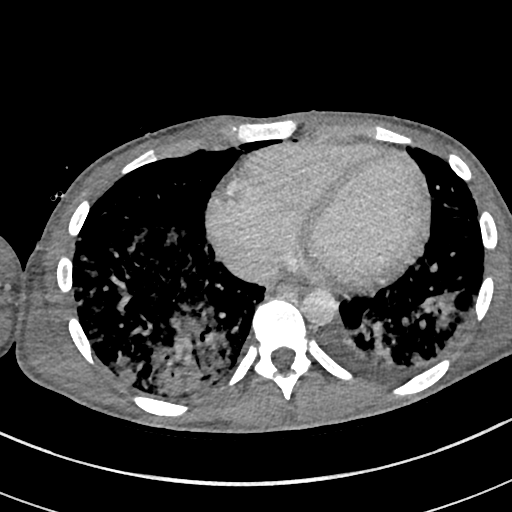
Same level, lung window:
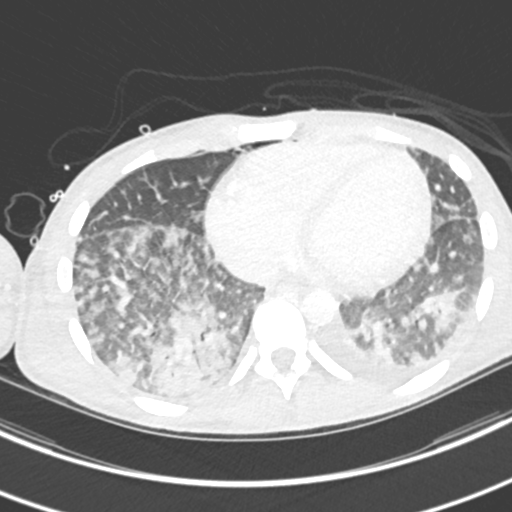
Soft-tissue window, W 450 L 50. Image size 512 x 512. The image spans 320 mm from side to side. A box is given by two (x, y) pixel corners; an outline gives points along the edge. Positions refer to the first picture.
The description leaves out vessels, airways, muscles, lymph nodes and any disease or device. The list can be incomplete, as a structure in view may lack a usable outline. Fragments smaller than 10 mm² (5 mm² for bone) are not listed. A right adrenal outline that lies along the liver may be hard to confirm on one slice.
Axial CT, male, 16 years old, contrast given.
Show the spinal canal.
At (272, 347)-(293, 368).
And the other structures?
- Right lung: outline (264, 141) (263, 146) (238, 156) (210, 192) (203, 212) (205, 249) (209, 245) (213, 259) (232, 275) (264, 289) (262, 298) (253, 301) (253, 315) (245, 338) (237, 341) (233, 338) (238, 334) (237, 325) (225, 329) (219, 324) (226, 313) (216, 312) (205, 296) (195, 301) (188, 298) (177, 304) (168, 319) (173, 330) (170, 343) (166, 343) (162, 335) (155, 341) (149, 338) (145, 343) (149, 350) (146, 357) (132, 357) (119, 350) (113, 360) (102, 361) (92, 346) (96, 340) (84, 332) (80, 322) (78, 308) (82, 301) (74, 295) (82, 288) (72, 279) (76, 243) (81, 238) (79, 234) (91, 207) (118, 180) (146, 164) (166, 158) (181, 158) (201, 150) (218, 152) with a hole (171, 231) (178, 235) (175, 242) (167, 241) with a hole (133, 243) (135, 249) (129, 255) (126, 248) with a hole (112, 274) (126, 283) (132, 295) (122, 313) (115, 306) (120, 296) (109, 279) with a hole (148, 321) (153, 329) (146, 338) (139, 334) (130, 335) (135, 327) (141, 325) (144, 328); 93.6 cm²
- Heart: outline (284, 144) (382, 145) (404, 152) (417, 165) (428, 193) (428, 238) (422, 252) (401, 275) (376, 289) (345, 292) (283, 278) (264, 283) (249, 281) (236, 275) (218, 259) (205, 222) (206, 209) (215, 189) (249, 154); 109.0 cm²
- Esophagus: (271, 281)-(303, 300); 2.0 cm²
- Left lung: outline (409, 148) (419, 148) (441, 158) (467, 185) (477, 208) (484, 255) (481, 283) (467, 309) (458, 309) (454, 303) (455, 295) (447, 291) (427, 297) (420, 305) (424, 313) (435, 318) (439, 328) (451, 330) (451, 335) (434, 356) (425, 359) (416, 355) (404, 364) (392, 358) (390, 348) (383, 341) (384, 330) (380, 321) (364, 320) (350, 329) (342, 321) (339, 307) (343, 301) (356, 296) (373, 296) (401, 276) (424, 252) (430, 235) (431, 197) (426, 178) (409, 154); (355, 334)-(372, 349); 50.1 cm²
- Bones: (57, 257)-(71, 291); outline (84, 201) (87, 202) (89, 207) (87, 214) (78, 232) (72, 235) (68, 229) (69, 222) (78, 206); outline (73, 318) (80, 325) (89, 343) (92, 362) (88, 361) (83, 356) (72, 339) (68, 327) (70, 320); outline (150, 150) (153, 151) (153, 155) (155, 157) (154, 160) (148, 161) (124, 173) (122, 171) (128, 164); (134, 397)-(186, 416); outline (251, 346) (254, 347) (256, 350) (256, 354) (253, 361) (244, 375) (236, 382) (230, 384) (232, 377); (238, 120)-(295, 141); outline (274, 299) (291, 304) (300, 313) (305, 328) (304, 338) (307, 341) (305, 355) (310, 361) (307, 369) (297, 378) (288, 399) (285, 398) (281, 388) (272, 378) (264, 377) (255, 369) (260, 360) (258, 350) (260, 342) (253, 327) (254, 316) (261, 305) with a hole (283, 345) (290, 347) (296, 353) (291, 365) (296, 372) (287, 377) (280, 375) (274, 377) (273, 373) (276, 369) (271, 362) (270, 354) (274, 349); outline (312, 340) (325, 354) (348, 372) (351, 377) (349, 379) (343, 379) (328, 371) (310, 352) (309, 344); outline (377, 127) (389, 130) (391, 132) (406, 137) (410, 141) (406, 143) (400, 143) (377, 139) (375, 136); outline (444, 360) (448, 362) (447, 369) (443, 375) (430, 386) (411, 394) (401, 395) (396, 394) (394, 392) (397, 388) (404, 385) (417, 375) (423, 373); outline (452, 154) (457, 156) (468, 167) (471, 175) (469, 179) (464, 179) (458, 175) (451, 167) (449, 158); (475, 278)-(493, 319); (480, 212)-(497, 248)
- Skin surface: outline (314, 110) (368, 112) (419, 122) (451, 136) (479, 161) (511, 212) (509, 358) (420, 401) (365, 419) (273, 433) (193, 433) (138, 425) (89, 409) (39, 385) (11, 355) (1, 355) (1, 239) (18, 255) (26, 256) (42, 233) (59, 197) (97, 159) (144, 134) (197, 118) (217, 115) (264, 118)